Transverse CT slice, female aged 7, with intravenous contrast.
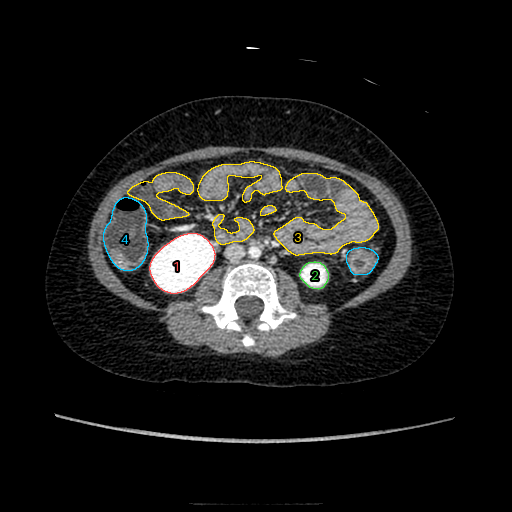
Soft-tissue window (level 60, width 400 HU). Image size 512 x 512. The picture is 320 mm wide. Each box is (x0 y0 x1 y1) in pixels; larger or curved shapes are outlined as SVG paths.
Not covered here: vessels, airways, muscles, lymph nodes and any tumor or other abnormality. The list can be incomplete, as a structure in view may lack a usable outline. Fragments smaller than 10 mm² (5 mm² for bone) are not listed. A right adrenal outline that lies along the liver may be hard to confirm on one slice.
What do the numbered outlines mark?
1: right kidney
2: left kidney
3: small intestine
4: large intestine
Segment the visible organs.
- Small intestine: outline M165 172H176L182 174L192 182L193 191L190 194L182 193L177 188H174L168 191L159 192L156 195L159 198L185 210L188 212V215L161 220L151 212L149 206L144 201L127 193L132 186L143 181L151 182L156 175Z; (197 161 282 202); outline M218 214L224 215L223 219L218 225L221 228L226 229L228 232H235L239 229L238 223L234 220V218L236 217L248 219L252 224L254 230L246 239L242 241H233L225 244H220L215 239L214 228L212 225L214 218Z; (260 205 276 215); outline M301 173H317L326 178L336 177L343 180L358 194L360 200L367 203L377 220L378 229L369 239L352 241L331 254L313 252L295 255L288 251L273 233L293 218L301 217L306 222L330 229L345 217L336 210L330 199H313L303 190L286 191L287 182Z
- Large intestine: outline M123 197L138 201L146 213L147 253L142 263L132 270L118 268L110 259L103 241V232L110 221L114 205Z; (346 247 378 274)
- Right kidney: outline M187 233L200 234L209 241L215 253L213 263L186 290L177 293L164 291L156 285L150 274V262L164 245Z
- Left kidney: (299 261 328 289)
- Skeleton: outline M249 263L261 266L272 273L278 303L283 309L291 311L295 316L284 318L274 328L269 326L266 330L261 329L259 325L265 323L260 319L264 310V301L257 295L245 293L238 296L234 302L237 315L234 321L239 329L218 327L214 316L205 312L202 308L215 306L222 297L223 284L227 275L234 268Z; (242 336 253 346)
- Outer skin contour: outline M230 95L297 98L329 106L350 116L390 149L432 200L449 243L453 293L436 339L409 366L378 379L332 387L145 383L92 365L76 354L57 333L46 302V265L60 220L81 183L119 141L150 118L186 102Z